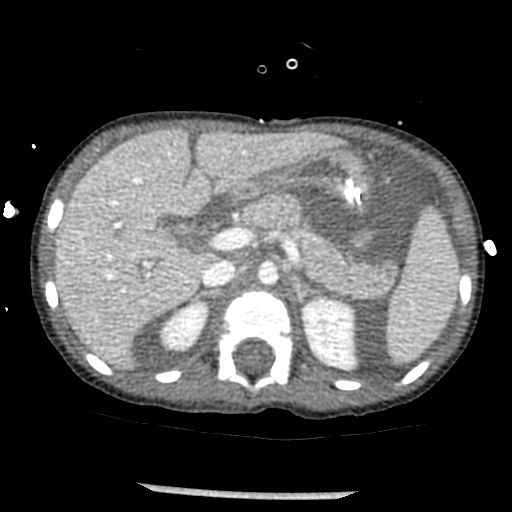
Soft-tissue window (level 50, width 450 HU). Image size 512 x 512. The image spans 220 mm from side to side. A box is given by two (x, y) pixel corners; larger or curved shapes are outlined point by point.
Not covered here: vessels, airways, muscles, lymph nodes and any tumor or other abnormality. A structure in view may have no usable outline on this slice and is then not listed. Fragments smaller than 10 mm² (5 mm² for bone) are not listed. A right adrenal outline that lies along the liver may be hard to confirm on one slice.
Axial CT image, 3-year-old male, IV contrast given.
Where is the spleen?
Outline (427, 205) (435, 207) (445, 222) (459, 267) (458, 288) (447, 321) (434, 341) (414, 359) (396, 364) (391, 360) (387, 346) (388, 307) (402, 276) (414, 225) (420, 211).
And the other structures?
Liver: outline (170, 128) (186, 131) (193, 167) (199, 136) (212, 130) (234, 133) (314, 132) (348, 143) (322, 149) (295, 162) (240, 180) (223, 193) (212, 195) (192, 215) (166, 212) (158, 217) (156, 226) (171, 233) (179, 248) (211, 253) (219, 258) (206, 266) (197, 288) (186, 300) (150, 319) (136, 331) (131, 348) (134, 367) (126, 370) (93, 353) (70, 326) (56, 283) (56, 239) (77, 184) (102, 156) (132, 138)
Right kidney: outline (197, 301) (205, 302) (209, 310) (207, 319) (199, 336) (192, 346) (186, 350) (174, 351) (166, 349) (160, 341) (162, 325) (176, 311)
Right adrenal: (189, 290)-(218, 300)
Duodenum: (232, 182)-(262, 199)
Vertebral canal: outline (247, 340) (261, 341) (266, 344) (269, 348) (271, 358) (269, 364) (265, 368) (259, 370) (246, 370) (241, 368) (236, 363) (234, 358) (235, 349) (240, 343)
Pancreas: outline (278, 192) (290, 193) (299, 199) (303, 215) (312, 230) (327, 238) (346, 261) (371, 265) (385, 260) (395, 262) (397, 276) (387, 292) (372, 299) (352, 298) (337, 293) (304, 272) (299, 245) (291, 234) (280, 228) (252, 226) (243, 221) (241, 213) (245, 205) (265, 194)
Stomach: outline (336, 148) (350, 150) (360, 156) (373, 173) (371, 204) (364, 215) (349, 212) (331, 195) (309, 185) (295, 185) (277, 190) (267, 190) (262, 186) (263, 177) (320, 152)
Left adrenal: (295, 282)-(322, 303)
Left kidney: outline (320, 298) (338, 300) (349, 305) (353, 310) (354, 345) (359, 363) (356, 368) (332, 367) (321, 362) (311, 351) (304, 333) (302, 308) (308, 301)
Small bowel: (352, 228)-(375, 251)
Bone: (45, 281)-(57, 307); (47, 200)-(63, 229); (86, 354)-(111, 374); (156, 371)-(180, 382); outline (247, 293) (267, 293) (280, 300) (286, 309) (290, 329) (287, 333) (280, 334) (290, 339) (291, 351) (287, 380) (283, 384) (274, 381) (255, 387) (261, 379) (270, 375) (276, 358) (272, 346) (257, 336) (240, 340) (231, 352) (235, 372) (247, 382) (248, 386) (218, 377) (219, 341) (223, 334) (230, 331) (224, 326) (227, 323) (224, 319) (226, 310) (233, 300); (335, 380)-(360, 390); (402, 361)-(428, 384); (459, 275)-(471, 303)
Body surface (skin): outline (164, 110) (215, 111) (262, 118) (308, 115) (362, 118) (407, 131) (443, 154) (470, 193) (489, 247) (477, 322) (465, 348) (447, 372) (424, 393) (406, 403) (366, 415) (331, 419) (309, 419) (275, 410) (245, 414) (171, 411) (122, 401) (80, 378) (49, 340) (34, 304) (30, 248) (36, 214) (53, 174) (88, 135) (123, 116)